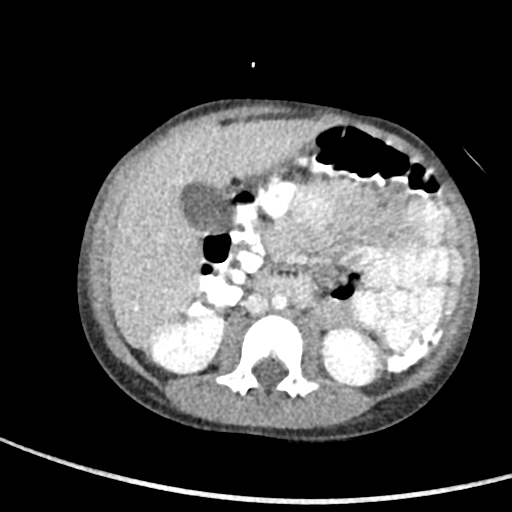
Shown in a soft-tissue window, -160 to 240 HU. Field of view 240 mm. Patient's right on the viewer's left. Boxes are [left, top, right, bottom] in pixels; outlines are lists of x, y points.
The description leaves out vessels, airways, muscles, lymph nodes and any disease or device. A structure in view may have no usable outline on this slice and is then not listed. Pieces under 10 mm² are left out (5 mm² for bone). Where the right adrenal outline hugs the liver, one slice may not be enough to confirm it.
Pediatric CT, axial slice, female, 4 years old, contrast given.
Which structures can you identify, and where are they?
| Structure | Location |
|---|---|
| Liver | outline 290,118 330,123 314,132 292,153 258,173 235,174 222,184 207,178 192,178 182,183 177,195 178,208 185,222 199,236 197,288 178,316 149,333 145,350 132,347 112,317 103,275 108,216 129,172 157,146 192,128 |
| Right kidney | outline 205,315 221,317 222,334 213,357 202,369 187,374 174,373 153,359 149,348 149,339 154,330 164,324 |
| Gallbladder | [179, 180, 233, 233] |
| Large bowel | outline 235,177 241,178 255,194 261,221 260,235 265,245 264,259 248,276 241,296 227,311 187,317 185,312 200,284 202,238 226,232 233,225 235,210 227,186; outline 338,123 360,126 425,163 439,179 445,198 410,194 401,187 388,188 347,176 330,178 303,168 297,162 297,157 310,138 326,126; [330, 269, 362, 301]; outline 438,314 442,319 443,325 441,335 433,348 407,369 395,372 383,370 381,367 382,358 401,351 416,334 |
| Duodenum | [247, 263, 318, 309] |
| Small bowel | outline 273,175 297,180 348,179 362,185 397,189 409,196 443,202 459,228 459,252 464,268 451,317 446,320 439,312 435,313 396,351 389,349 369,330 322,325 314,315 315,304 322,299 352,301 362,289 364,273 357,267 349,267 338,275 325,273 298,251 291,252 284,261 277,261 269,255 262,229 270,219 260,205 258,188 |
| Left kidney | outline 337,328 346,328 359,332 371,340 377,348 379,369 369,382 363,385 345,384 334,379 326,369 322,356 323,341 328,332 |
| Bone | outline 274,316 289,320 297,328 302,340 301,375 308,382 317,384 317,387 304,395 298,392 294,396 285,390 278,389 277,386 288,375 289,370 285,363 271,351 251,367 257,386 248,388 242,394 238,390 234,391 229,386 219,383 216,380 218,377 230,374 238,366 244,336 252,325 259,320 |
| Body surface (skin) | outline 246,96 315,102 394,122 433,150 469,206 479,244 480,287 465,350 446,383 424,406 373,435 344,441 291,443 251,435 188,429 144,407 123,391 97,360 82,328 76,297 78,254 90,207 110,169 136,142 175,114 210,100 |